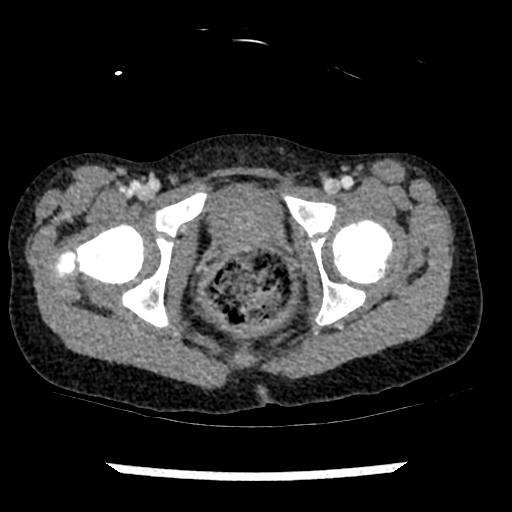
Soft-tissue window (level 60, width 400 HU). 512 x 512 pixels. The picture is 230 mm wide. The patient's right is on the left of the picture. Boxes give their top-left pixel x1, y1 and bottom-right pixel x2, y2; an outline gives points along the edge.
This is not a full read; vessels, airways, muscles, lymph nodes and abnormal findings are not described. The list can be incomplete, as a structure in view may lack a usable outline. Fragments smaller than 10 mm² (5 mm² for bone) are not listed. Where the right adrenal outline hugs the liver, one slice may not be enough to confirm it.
Axial CT image, female, 5 years old, IV contrast given.
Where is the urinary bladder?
Outline [238, 183, 259, 184, 269, 189, 279, 199, 283, 209, 283, 223, 269, 238, 255, 242, 233, 243, 219, 238, 210, 229, 209, 209, 212, 198, 222, 188].
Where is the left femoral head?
Outline [361, 219, 373, 221, 383, 227, 391, 238, 393, 248, 391, 259, 383, 275, 371, 283, 359, 283, 342, 274, 336, 265, 333, 253, 336, 235, 348, 224].
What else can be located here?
- Right proximal femur: outline [121, 225, 133, 228, 143, 238, 146, 247, 142, 265, 131, 279, 119, 284, 110, 284, 98, 281, 78, 269, 64, 277, 58, 274, 54, 262, 62, 252, 76, 248, 100, 233]
- Rectum: outline [260, 242, 274, 246, 289, 260, 297, 280, 295, 305, 286, 320, 270, 331, 257, 335, 232, 334, 220, 328, 204, 311, 198, 284, 223, 251, 237, 245]
- Other bones: outline [160, 237, 168, 242, 172, 242, 173, 245, 163, 291, 163, 305, 167, 317, 167, 324, 158, 327, 146, 321, 125, 306, 122, 303, 122, 296, 125, 292, 139, 285, 145, 279, 150, 278, 157, 271, 161, 261, 161, 254, 156, 240]; outline [200, 192, 206, 195, 201, 211, 192, 219, 180, 224, 174, 236, 171, 236, 164, 231, 159, 231, 156, 228, 156, 213, 159, 210, 180, 202]; outline [286, 196, 296, 197, 312, 202, 322, 202, 334, 206, 335, 214, 329, 228, 324, 232, 316, 232, 310, 236, 292, 215, 285, 200]; outline [320, 238, 325, 239, 321, 247, 321, 264, 327, 278, 333, 283, 346, 284, 350, 287, 361, 290, 365, 294, 365, 298, 361, 305, 335, 321, 322, 325, 316, 321, 316, 318, 322, 306, 323, 284, 311, 244, 313, 241, 315, 242]
- Skin surface: outline [227, 134, 276, 136, 340, 154, 405, 153, 419, 157, 439, 170, 463, 204, 477, 257, 481, 318, 466, 352, 443, 369, 378, 393, 300, 406, 269, 406, 227, 415, 151, 411, 75, 393, 42, 377, 22, 353, 9, 311, 9, 230, 15, 208, 30, 183, 51, 164, 76, 154, 100, 153, 133, 160, 152, 160, 199, 140]